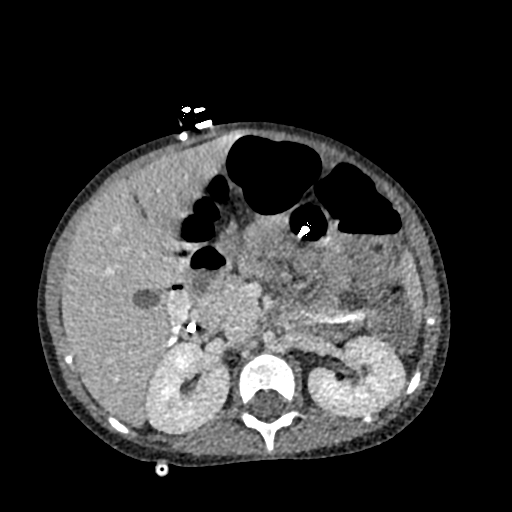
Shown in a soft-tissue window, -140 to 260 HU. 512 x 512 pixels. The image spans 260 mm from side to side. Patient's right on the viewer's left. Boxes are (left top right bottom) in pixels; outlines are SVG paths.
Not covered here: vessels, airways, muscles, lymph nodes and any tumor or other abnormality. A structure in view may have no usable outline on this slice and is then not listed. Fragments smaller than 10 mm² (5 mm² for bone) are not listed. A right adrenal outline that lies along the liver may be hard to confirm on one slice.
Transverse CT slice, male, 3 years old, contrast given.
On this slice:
- Liver: outline M237 129L222 159L177 221L165 284H138L129 292V301L137 310H160L166 316L168 330L167 345L144 391V421L138 427L130 425L96 401L70 353L63 322L62 289L72 241L89 209L115 182L165 156Z
- Gallbladder: (130 285 164 310)
- Right kidney: outline M179 342H193L220 359L229 370L230 382L225 400L208 422L191 431L170 433L148 422L144 397L158 364L167 351Z
- Large intestine: outline M247 131L295 138L337 154L371 175L397 206L405 221L407 238L400 258L401 278L408 297L423 315L417 348L412 356L397 353L385 340L366 329L364 304L353 286L348 252L326 212L308 195L291 209L273 217L252 214L237 194L232 196L229 204L221 208L214 238L195 247L188 258L184 281L189 303L179 324L178 339L168 346L169 324L164 300L176 227L238 135Z
- Duodenum: outline M214 242L233 259L234 263L222 286L203 308L202 316L211 330L212 336L204 343L199 344L191 340H182L178 334L191 302V294L186 284V271L192 252L199 246H206Z; (272 300 293 330)
- Pancreas: (203 274 259 331)
- Stomach: (217 232 241 255)
- Small intestine: outline M308 197L323 210L347 253L352 287L361 299L363 331L338 343L319 333H304L296 329L287 286L283 281L271 276L251 277L236 266L247 224L283 215Z
- Spinal canal: (250 390 287 422)
- Left kidney: outline M360 335L376 337L391 348L404 370L405 384L396 399L379 411L359 416H338L314 401L308 391V376L314 368L320 366L351 378H362L366 369L344 351L345 344Z
- Spleen: outline M406 250L409 251L412 255L413 263L421 284L423 293L422 309L418 308L413 302L408 294L404 283L401 270V259Z
- Bones: (109 418 127 432); (240 354 294 402); outline M290 412H296L297 414L292 418L291 422L288 425L281 426L275 431L273 435V447L270 450L268 449L266 441L262 434L254 427L247 426L242 417L245 413H247L261 422L271 423L280 418L284 414Z; (407 373 419 393)
- Skin surface: outline M199 121L278 123L334 138L393 178L427 220L437 242L447 280L450 313L447 354L441 376L428 402L407 426L391 438L361 451L324 458L270 459L161 470L104 442L74 415L62 399L50 375L38 328V287L50 239L74 198L107 164L137 146Z